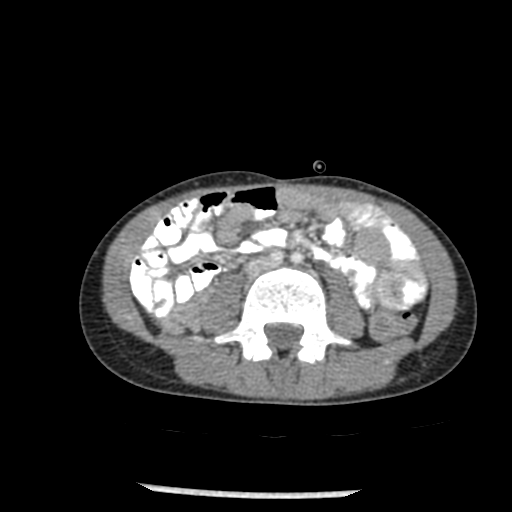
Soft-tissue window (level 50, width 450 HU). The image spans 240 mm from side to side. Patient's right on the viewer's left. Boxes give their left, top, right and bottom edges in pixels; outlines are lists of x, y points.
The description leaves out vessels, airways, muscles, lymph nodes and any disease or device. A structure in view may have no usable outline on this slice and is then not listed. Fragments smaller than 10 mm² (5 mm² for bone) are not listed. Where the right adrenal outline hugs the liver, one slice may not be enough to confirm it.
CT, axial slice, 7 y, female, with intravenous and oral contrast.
On this slice:
- Small bowel: outline (261, 187) (301, 190) (381, 208) (405, 233) (419, 255) (426, 277) (424, 296) (411, 307) (391, 307) (377, 302) (364, 308) (345, 273) (319, 259) (309, 248) (285, 250) (271, 247) (250, 254) (206, 253) (224, 268) (211, 280) (203, 294) (196, 329) (178, 319) (156, 317) (140, 303) (130, 288) (132, 264) (165, 214) (178, 204) (207, 193); area 50.7 cm²
- Large bowel: left=157, top=320, right=187, bottom=334; outline (378, 306) (381, 306) (388, 310) (414, 310) (417, 318) (412, 330) (409, 333) (396, 338) (383, 342) (377, 342) (370, 333) (369, 320) (372, 311); area 3.6 cm²
- Bone: outline (275, 270) (310, 275) (318, 283) (324, 297) (327, 327) (349, 343) (328, 343) (322, 359) (310, 363) (298, 357) (303, 347) (299, 342) (304, 332) (301, 324) (270, 322) (263, 326) (266, 345) (271, 351) (267, 359) (254, 361) (245, 358) (242, 344) (237, 340) (215, 341) (216, 337) (232, 332) (239, 325) (250, 288)
- Body surface (skin): outline (319, 169) (366, 182) (399, 196) (429, 217) (455, 246) (473, 284) (476, 324) (468, 349) (453, 369) (425, 387) (393, 397) (338, 405) (280, 405) (221, 401) (149, 390) (116, 375) (97, 358) (82, 329) (80, 289) (94, 250) (123, 215) (154, 194) (203, 175) (247, 172) (269, 179) (285, 179)